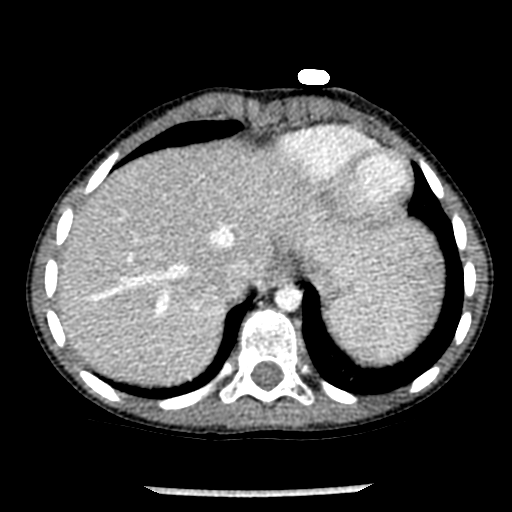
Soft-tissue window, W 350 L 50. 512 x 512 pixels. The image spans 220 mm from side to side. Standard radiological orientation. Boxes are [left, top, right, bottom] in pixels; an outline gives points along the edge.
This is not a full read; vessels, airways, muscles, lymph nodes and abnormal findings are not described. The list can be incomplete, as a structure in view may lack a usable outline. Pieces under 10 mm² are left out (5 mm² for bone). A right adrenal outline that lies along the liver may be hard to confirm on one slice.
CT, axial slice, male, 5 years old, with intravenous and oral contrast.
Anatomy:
- Spinal canal: [254, 363, 282, 389]
- Right lung: outline 248,296 252,297 251,305 240,326 235,345 218,372 210,380 190,391 159,399 141,397 124,389 123,387 126,385 171,386 180,384 196,376 210,362 216,351 226,313 233,305; outline 194,119 232,119 241,124 241,129 234,135 217,141 187,147 169,148 139,157 132,157 132,154 140,145 162,130 179,122
- Left lung: outline 416,170 423,175 451,225 463,279 459,319 441,355 413,379 382,392 348,391 326,380 312,361 303,334 304,295 309,289 316,293 320,318 331,342 342,355 362,368 392,367 403,362 425,341 440,316 447,274 438,237 410,210
- Heart: outline 335,123 347,124 380,144 403,152 412,174 410,190 404,200 368,216 343,215 335,211 322,190 299,167 277,158 269,149 268,145 274,139 285,134
- Esophagus: [265, 258, 297, 287]
- Liver: outline 228,141 248,144 266,153 301,181 334,217 345,224 368,227 406,217 422,225 435,241 444,272 439,309 427,331 420,335 422,296 408,281 386,274 370,275 342,289 325,307 323,289 304,259 294,253 277,251 269,256 263,271 231,300 219,327 216,348 193,376 180,381 150,383 116,377 93,367 70,338 60,303 64,251 79,211 109,176 132,162 165,150
- Spleen: outline 377,277 406,284 418,294 420,301 415,343 397,360 386,362 370,361 345,351 332,333 326,316 327,310 348,289
- Skeleton: [45, 260, 57, 296]; [47, 311, 64, 346]; [56, 209, 72, 244]; [80, 371, 118, 400]; outline 116,152 117,157 111,165 105,177 91,191 86,192 86,187 93,174 110,156; [160, 384, 211, 409]; outline 265,310 282,314 293,328 297,358 294,370 300,381 310,390 312,401 308,404 299,404 286,394 270,401 264,401 249,393 242,394 228,403 222,400 221,391 234,380 239,371 238,357 242,350 244,326 256,312 with a hole 262,360 275,361 284,373 284,378 268,392 259,388 249,375 253,367; [222, 365, 230, 373]; [323, 382, 355, 403]; [411, 367, 438, 391]; [421, 161, 443, 197]; [452, 215, 466, 249]; [456, 312, 470, 343]; [464, 262, 476, 295]
- Outer skin contour: outline 334,85 377,104 403,123 448,173 481,227 492,264 491,300 481,331 458,369 425,399 395,415 356,427 321,432 181,433 123,419 84,397 60,374 44,352 32,326 26,301 27,271 36,239 54,203 72,178 137,118 191,92 212,87 285,87 311,91